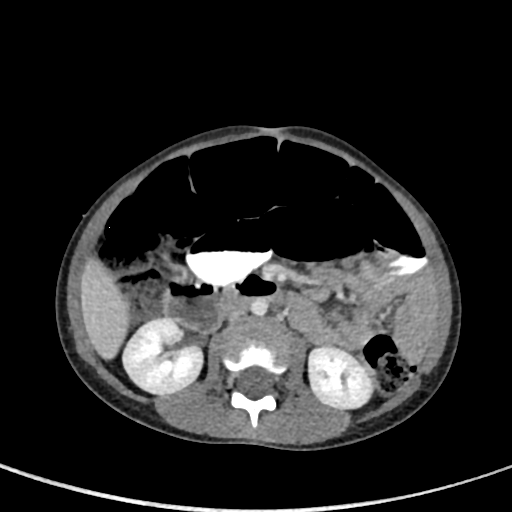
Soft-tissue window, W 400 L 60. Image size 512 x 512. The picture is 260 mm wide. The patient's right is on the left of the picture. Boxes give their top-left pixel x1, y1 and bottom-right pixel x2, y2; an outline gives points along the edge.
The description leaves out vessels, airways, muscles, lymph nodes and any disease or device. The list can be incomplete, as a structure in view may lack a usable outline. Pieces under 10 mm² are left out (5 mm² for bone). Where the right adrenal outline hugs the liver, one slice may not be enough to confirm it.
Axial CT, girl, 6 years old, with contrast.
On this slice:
| Structure | Location |
|---|---|
| Spinal canal | x1=237 y1=368 x2=273 y2=398 |
| Liver | outline [91, 256, 97, 261, 114, 286, 126, 314, 124, 338, 118, 351, 111, 359, 106, 359, 97, 352, 88, 337, 84, 324, 82, 279, 86, 264]; about 8.2 cm² on this slice |
| Duodenum | outline [175, 266, 183, 266, 197, 280, 218, 286, 226, 286, 249, 272, 256, 272, 276, 282, 284, 300, 281, 305, 276, 306, 263, 297, 243, 300, 228, 295, 221, 302, 222, 317, 219, 327, 211, 332, 199, 331, 165, 314, 166, 275]; about 10.8 cm² on this slice |
| Small intestine | outline [355, 164, 370, 171, 399, 199, 417, 227, 431, 260, 438, 313, 433, 335, 419, 361, 403, 349, 393, 329, 392, 314, 402, 303, 402, 296, 395, 297, 373, 314, 369, 322, 372, 329, 356, 349, 314, 344, 289, 324, 286, 292, 294, 292, 309, 300, 328, 324, 345, 324, 360, 310, 360, 301, 335, 278, 272, 255, 235, 280, 223, 284, 199, 278, 186, 260, 193, 245, 220, 218, 253, 220, 278, 207, 301, 207, 333, 200, 341, 193]; about 59.9 cm² on this slice |
| Large intestine | outline [262, 134, 313, 144, 347, 159, 349, 170, 338, 193, 332, 198, 302, 205, 276, 205, 252, 218, 223, 217, 216, 212, 214, 222, 187, 250, 172, 258, 173, 263, 164, 276, 163, 311, 156, 317, 130, 326, 124, 301, 96, 255, 101, 230, 111, 210, 146, 172, 160, 162, 178, 154, 186, 154, 189, 160, 195, 150]; x1=359 y1=332 x2=419 y2=396; about 60.9 cm² on this slice |
| Right kidney | outline [163, 317, 171, 318, 182, 329, 183, 335, 175, 343, 165, 343, 162, 349, 168, 352, 195, 345, 201, 350, 202, 364, 196, 377, 185, 387, 160, 394, 141, 388, 129, 377, 123, 365, 123, 353, 126, 344, 138, 329, 152, 320]; about 11.1 cm² on this slice |
| Left kidney | outline [317, 347, 340, 349, 354, 357, 365, 368, 372, 382, 372, 391, 364, 404, 350, 409, 339, 409, 324, 404, 314, 395, 309, 383, 308, 357, 310, 352]; about 8.2 cm² on this slice |
| Skeleton | outline [250, 346, 264, 348, 269, 351, 272, 356, 273, 365, 277, 368, 281, 368, 282, 370, 280, 372, 276, 372, 257, 364, 249, 365, 238, 370, 232, 370, 227, 367, 226, 361, 228, 360, 236, 363, 240, 359, 242, 352]; outline [236, 392, 242, 394, 252, 401, 259, 400, 265, 396, 270, 396, 274, 400, 275, 406, 272, 409, 262, 409, 258, 413, 257, 422, 254, 425, 251, 421, 250, 415, 245, 409, 235, 407, 232, 404, 232, 396] |
| Outer skin contour | outline [225, 127, 263, 131, 306, 127, 342, 140, 408, 192, 427, 212, 443, 237, 455, 266, 461, 297, 461, 321, 455, 354, 443, 381, 430, 399, 407, 419, 383, 433, 350, 446, 315, 452, 189, 441, 156, 431, 122, 415, 95, 395, 68, 361, 56, 323, 56, 284, 66, 247, 82, 217, 113, 183, 129, 171, 183, 140] |